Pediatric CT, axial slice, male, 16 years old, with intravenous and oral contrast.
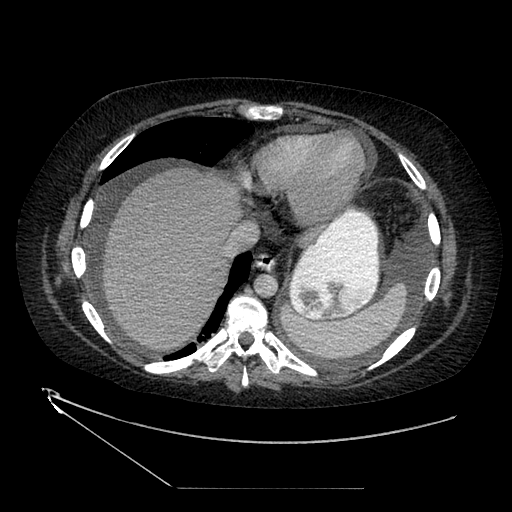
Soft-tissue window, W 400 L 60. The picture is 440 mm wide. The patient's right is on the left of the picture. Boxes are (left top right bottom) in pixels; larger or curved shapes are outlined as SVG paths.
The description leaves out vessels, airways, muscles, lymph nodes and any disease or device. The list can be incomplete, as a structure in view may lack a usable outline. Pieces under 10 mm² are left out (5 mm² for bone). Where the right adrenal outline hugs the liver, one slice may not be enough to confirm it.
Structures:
| Organ or tissue | Where |
|---|---|
| Spinal canal | (238 332 254 345) |
| Right lung | outline M182 118H228L244 122L253 130L212 165L186 157L167 155L147 159L104 181L102 179L105 170L141 133L159 124Z; (175 345 194 356); outline M245 253H249L251 256L247 278L237 287L228 299L227 304L225 306V310L223 312V315L217 328L207 335L203 332L204 327L216 308L219 298L224 292V289L230 277L232 265L237 257Z |
| Heart | outline M338 128L348 129L365 155L355 193L332 216L312 224L298 225L292 220L286 202L264 190L252 169L250 156L283 135L322 133Z |
| Esophagus | (257 253 275 271) |
| Liver | outline M180 167L231 179L240 191L242 208L234 234L225 249L228 265L225 283L206 319L187 340L157 349L135 342L116 323L104 292L102 256L110 224L127 195L159 172Z; outline M318 226H322L323 228L317 237L307 245L300 247L297 244L300 237L307 231Z |
| Spleen | outline M398 282L406 288L401 319L383 341L358 355L344 358L311 355L292 342L280 321L279 310L284 303H288L301 317L313 322L344 320L377 303Z |
| Stomach | outline M354 207L367 212L377 224L380 271L376 293L365 306L349 315L332 319L307 317L294 307L290 297V281L296 262L340 214Z |
| Skeleton | (71 247 86 277); outline M89 200H91L94 203L92 215L87 225L81 227L80 220L84 210V206Z; outline M85 301L91 304L97 312L104 326L103 330L109 338L110 342L107 341L95 329L86 317L82 308V304Z; outline M131 134L134 135L130 141L107 166L100 169L99 167L101 161L106 154L116 144Z; outline M246 294L265 309L271 332L295 356L314 369L315 375L302 374L287 366H282L276 374L267 368L258 353L244 356L234 351L213 372L208 370V365L204 361L195 358L185 368L173 372L153 373L146 370L147 364L177 360L194 353L228 325L229 304L233 299Z with a hole M241 331L248 332L253 338L249 348L238 343L237 338Z; (242 367 248 386); (246 106 282 119); outline M412 327L414 328L413 335L397 353L379 365L371 369L368 368L372 364L381 359L389 345L400 334Z; outline M400 154L410 161L419 172L425 182L426 186L424 188L419 187L410 177L400 160Z; (424 268 440 300); (427 213 440 244) |
| Outer skin contour | outline M211 76L299 80L382 94L423 108L450 128L467 151L491 196L503 242L501 274L493 311L479 346L460 371L424 389L373 403L296 411L245 409L130 391L73 367L48 348L26 308L15 251L20 211L40 168L74 121L103 96L141 84Z |